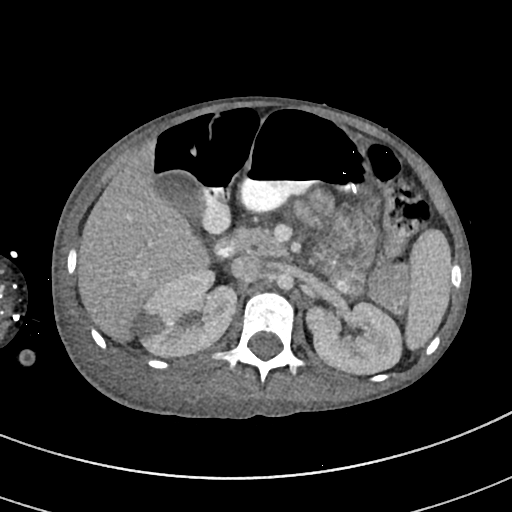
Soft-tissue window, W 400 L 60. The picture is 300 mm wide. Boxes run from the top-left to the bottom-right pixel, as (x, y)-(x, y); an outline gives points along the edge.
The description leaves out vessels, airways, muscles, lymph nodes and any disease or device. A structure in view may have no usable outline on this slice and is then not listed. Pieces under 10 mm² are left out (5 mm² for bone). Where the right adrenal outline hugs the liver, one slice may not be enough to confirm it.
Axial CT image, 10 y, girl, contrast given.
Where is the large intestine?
Outline (235, 107) (255, 108) (259, 123) (248, 159) (230, 189) (231, 225) (225, 231) (210, 234) (202, 224) (206, 195) (193, 174) (184, 168) (173, 168) (154, 175) (155, 137) (162, 130) (189, 118); outline (370, 141) (383, 143) (400, 155) (405, 175) (424, 193) (434, 214) (431, 224) (410, 249) (409, 295) (405, 314) (401, 317) (378, 305) (366, 292) (383, 238) (383, 200) (365, 150); about 47.6 cm² on this slice.
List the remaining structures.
Liver: outline (151, 140) (154, 141) (153, 191) (161, 202) (183, 219) (203, 244) (209, 264) (175, 277) (153, 290) (135, 315) (133, 338) (121, 343) (95, 322) (82, 300) (78, 284) (80, 247) (88, 219) (103, 192) (122, 166); about 47.4 cm² on this slice
Right kidney: outline (199, 270) (215, 273) (215, 279) (205, 294) (221, 285) (234, 290) (237, 304) (231, 321) (222, 335) (204, 349) (173, 358) (155, 355) (145, 348) (138, 337) (138, 312) (160, 287); about 21.9 cm² on this slice
Gallbladder: (154, 170)-(204, 226); about 6.2 cm² on this slice
Duodenum: (213, 233)-(238, 260); about 2.1 cm² on this slice
Pancreas: (234, 226)-(289, 257); about 4.2 cm² on this slice
Stomach: outline (281, 107) (311, 110) (346, 127) (365, 153) (371, 192) (365, 197) (349, 198) (335, 187) (317, 184) (305, 195) (293, 197) (275, 214) (245, 212) (237, 197) (243, 170) (250, 159) (263, 119) (270, 111); about 34.3 cm² on this slice
Spinal canal: (248, 332)-(281, 360)
Small intestine: outline (320, 185) (337, 190) (349, 200) (369, 197) (374, 187) (379, 193) (382, 208) (380, 241) (365, 282) (365, 300) (350, 303) (328, 283) (310, 249) (313, 228) (294, 216) (294, 199) (307, 196); about 23.3 cm² on this slice
Left kidney: outline (359, 302) (368, 302) (383, 310) (396, 323) (402, 336) (399, 361) (372, 375) (353, 375) (326, 364) (315, 351) (313, 336) (306, 325) (306, 315) (315, 304) (332, 310) (349, 311); about 18.9 cm² on this slice
Spleen: outline (429, 229) (442, 232) (448, 242) (451, 256) (450, 291) (447, 306) (436, 330) (424, 345) (412, 350) (406, 344) (412, 283) (411, 255) (420, 236); about 14.1 cm² on this slice
Skeleton: (68, 251)-(76, 272); (92, 330)-(105, 347); (149, 360)-(166, 368); outline (260, 294) (276, 294) (283, 298) (292, 309) (289, 347) (293, 356) (302, 362) (297, 366) (294, 375) (290, 371) (290, 364) (287, 363) (270, 368) (262, 380) (260, 370) (254, 364) (237, 359) (232, 365) (226, 360) (215, 359) (212, 356) (216, 352) (229, 352) (238, 346) (244, 329) (246, 306) (254, 296) with a hole (261, 329) (275, 332) (284, 345) (280, 353) (267, 361) (262, 361) (256, 357) (246, 345) (249, 338); (373, 375)-(386, 381); (426, 338)-(439, 353); (451, 266)-(460, 286)
Outer skin contour: (1, 256)-(27, 346); (20, 350)-(33, 363); outline (251, 97) (326, 106) (361, 116) (388, 130) (424, 159) (443, 184) (461, 220) (469, 247) (471, 283) (461, 325) (444, 353) (420, 378) (396, 393) (352, 407) (250, 419) (192, 419) (124, 407) (85, 379) (70, 359) (58, 333) (52, 301) (51, 265) (54, 237) (64, 205) (92, 163) (136, 128) (192, 106)